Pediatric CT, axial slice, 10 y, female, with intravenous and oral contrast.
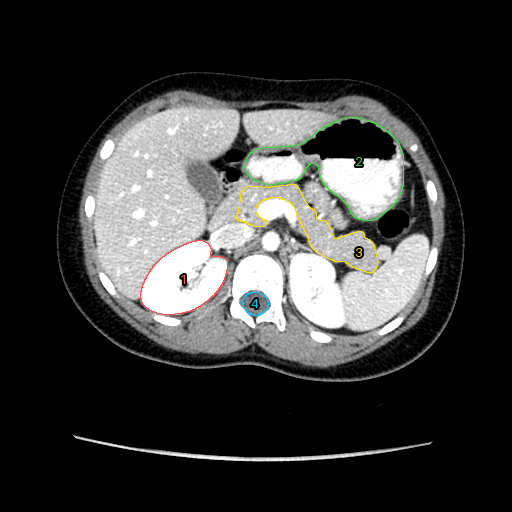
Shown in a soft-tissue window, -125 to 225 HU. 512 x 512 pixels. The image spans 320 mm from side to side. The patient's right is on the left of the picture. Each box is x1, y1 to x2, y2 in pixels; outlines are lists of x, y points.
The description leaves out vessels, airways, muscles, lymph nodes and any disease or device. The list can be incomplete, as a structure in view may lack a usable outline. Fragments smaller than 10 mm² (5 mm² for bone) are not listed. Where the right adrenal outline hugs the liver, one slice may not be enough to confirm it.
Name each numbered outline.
1: right kidney
2: stomach
3: pancreas
4: spinal canal
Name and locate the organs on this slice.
- Spinal canal: x1=242 y1=292 x2=268 y2=315
- Liver: outline [177, 107, 235, 110, 238, 128, 232, 143, 221, 153, 210, 158, 186, 158, 182, 162, 180, 171, 184, 182, 205, 207, 205, 226, 199, 234, 153, 261, 141, 281, 138, 298, 133, 299, 124, 295, 112, 282, 98, 253, 95, 211, 100, 182, 108, 160, 129, 130, 149, 116]; x1=242 y1=110 x2=334 y2=144
- Gallbladder: x1=183 y1=159 x2=222 y2=203
- Spleen: outline [417, 233, 426, 237, 428, 252, 419, 282, 408, 302, 391, 318, 373, 328, 359, 331, 349, 327, 342, 295, 344, 278, 351, 272, 373, 274, 404, 240]
- Stomach: outline [345, 117, 376, 123, 397, 140, 403, 154, 403, 185, 399, 197, 376, 219, 354, 217, 348, 206, 324, 185, 314, 163, 308, 165, 300, 178, 276, 184, 261, 183, 246, 173, 245, 161, 253, 150, 300, 144, 324, 126]
- Pancreas: outline [287, 184, 295, 184, 299, 188, 307, 204, 315, 210, 316, 217, 329, 224, 335, 238, 357, 231, 363, 232, 374, 245, 378, 261, 376, 268, 370, 273, 366, 272, 344, 261, 334, 261, 317, 253, 311, 247, 293, 205, 279, 197, 264, 199, 256, 206, 256, 213, 267, 221, 265, 225, 253, 226, 236, 219, 240, 193, 245, 187]
- Duodenum: outline [234, 192, 238, 192, 239, 195, 237, 199, 237, 207, 233, 217, 213, 230, 208, 230, 208, 224, 210, 219, 217, 208, 227, 197]
- Small intestine: outline [307, 181, 314, 181, 318, 183, 326, 191, 333, 202, 338, 206, 343, 216, 346, 219, 349, 218, 350, 222, 345, 228, 336, 228, 330, 220, 308, 200, 303, 191, 303, 185]
- Large intestine: x1=221 y1=147 x2=244 y2=192; x1=376 y1=207 x2=411 y2=240
- Left adrenal gland: x1=290 y1=242 x2=312 y2=251
- Right kidney: outline [196, 240, 203, 240, 209, 244, 211, 256, 220, 256, 227, 260, 226, 274, 218, 290, 207, 301, 190, 311, 161, 314, 146, 308, 141, 302, 140, 291, 152, 266, 171, 250]
- Left kidney: outline [299, 253, 322, 257, 333, 266, 335, 281, 339, 285, 341, 293, 345, 318, 342, 325, 332, 328, 318, 325, 306, 318, 294, 304, 290, 292, 289, 266, 292, 257]
- Bones: x1=85 y1=196 x2=94 y2=216; x1=99 y1=273 x2=115 y2=294; x1=100 y1=140 x2=114 y2=158; x1=154 y1=315 x2=179 y2=326; outline [256, 254, 271, 258, 282, 271, 281, 296, 284, 300, 281, 302, 281, 309, 285, 320, 282, 330, 272, 321, 256, 321, 257, 317, 270, 307, 269, 298, 260, 289, 250, 289, 238, 299, 238, 303, 253, 320, 253, 327, 243, 320, 235, 318, 230, 312, 234, 299, 232, 295, 234, 274, 245, 258]; x1=310 y1=331 x2=330 y2=342; x1=379 y1=317 x2=402 y2=334; x1=411 y1=145 x2=416 y2=150; x1=425 y1=248 x2=437 y2=273; x1=427 y1=181 x2=436 y2=200
- Skin surface: outline [182, 72, 221, 72, 282, 80, 362, 80, 391, 91, 416, 112, 429, 131, 455, 186, 465, 237, 461, 280, 451, 315, 438, 337, 416, 359, 385, 375, 357, 381, 301, 379, 255, 365, 204, 369, 179, 367, 147, 359, 119, 347, 83, 315, 64, 285, 56, 252, 58, 209, 70, 169, 91, 135, 126, 98, 153, 80]